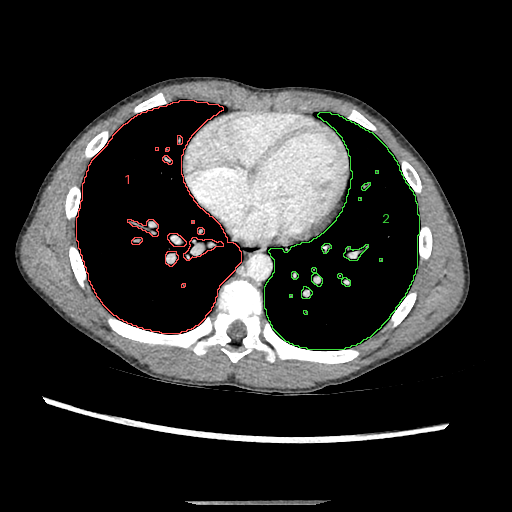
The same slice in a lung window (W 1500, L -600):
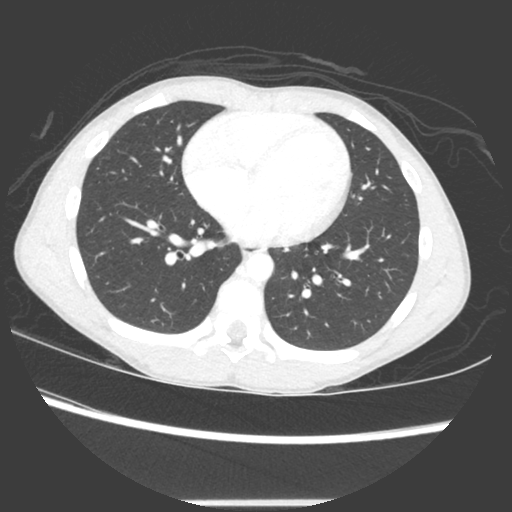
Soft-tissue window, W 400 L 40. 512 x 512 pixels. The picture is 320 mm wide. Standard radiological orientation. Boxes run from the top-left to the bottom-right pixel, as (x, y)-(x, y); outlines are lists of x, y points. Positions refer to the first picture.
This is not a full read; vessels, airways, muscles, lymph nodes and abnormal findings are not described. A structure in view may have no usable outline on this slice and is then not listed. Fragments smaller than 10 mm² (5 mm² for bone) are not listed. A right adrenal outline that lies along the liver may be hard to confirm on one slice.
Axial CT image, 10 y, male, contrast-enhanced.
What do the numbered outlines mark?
1: right lung
2: left lung
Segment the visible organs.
- Vertebral canal: (228, 321)-(246, 339)
- Right lung: outline (179, 100) (223, 107) (187, 142) (181, 156) (181, 173) (193, 199) (220, 224) (227, 241) (239, 247) (241, 262) (219, 286) (211, 310) (198, 325) (180, 333) (161, 333) (119, 319) (96, 296) (78, 248) (76, 217) (88, 165) (112, 135) (137, 114) with a hole (128, 219) (142, 225) (152, 219) (158, 225) (158, 234) (153, 236) (133, 226) with a hole (170, 233) (176, 233) (186, 243) (174, 246) (167, 238) with a hole (193, 237) (220, 241) (223, 245) (187, 260) (183, 254) with a hole (168, 251) (175, 251) (178, 256) (171, 266) (165, 262)
- Left lung: outline (319, 112) (338, 114) (358, 124) (387, 147) (415, 195) (419, 215) (417, 268) (405, 296) (370, 337) (344, 349) (307, 349) (285, 341) (272, 328) (264, 308) (264, 286) (274, 271) (274, 260) (268, 250) (282, 248) (286, 252) (291, 246) (308, 242) (322, 233) (342, 210) (350, 187) (352, 172) (348, 150) (336, 131) (317, 116) with a hole (366, 244) (368, 246) (356, 260) (343, 255) (348, 246) (353, 250) with a hole (314, 273) (322, 279) (319, 286) (311, 280) with a hole (304, 286) (312, 292) (308, 298) (301, 296)
- Heart: outline (234, 110) (311, 115) (331, 128) (341, 140) (348, 159) (347, 188) (339, 208) (317, 235) (281, 245) (236, 241) (190, 190) (183, 175) (183, 155) (188, 143) (209, 121)
- Esophagus: (241, 244)-(266, 254)
- Bone: (65, 187)-(80, 218); outline (71, 247) (75, 248) (79, 254) (85, 271) (83, 286) (80, 285) (76, 279) (71, 267) (69, 259) (69, 250); outline (104, 131) (107, 132) (107, 139) (103, 146) (93, 155) (89, 157) (86, 156) (85, 149) (87, 145) (98, 134); outline (207, 318) (209, 318) (211, 322) (210, 331) (199, 337) (187, 347) (170, 345) (166, 343) (150, 344) (137, 340) (132, 340) (116, 332) (108, 321) (110, 319) (114, 319) (135, 328) (148, 332) (153, 332) (156, 334) (179, 335) (195, 329); outline (159, 93) (162, 94) (165, 103) (155, 105) (142, 111) (137, 112) (134, 110) (136, 106); outline (237, 280) (247, 282) (259, 293) (260, 312) (256, 315) (260, 327) (258, 339) (273, 353) (273, 361) (268, 359) (268, 352) (262, 349) (252, 348) (236, 362) (233, 362) (222, 351) (222, 348) (224, 348) (230, 352) (241, 353) (247, 349) (243, 343) (247, 335) (247, 328) (239, 318) (228, 325) (225, 332) (229, 341) (225, 345) (218, 343) (207, 345) (203, 348) (205, 352) (199, 355) (194, 351) (199, 342) (206, 342) (215, 334) (214, 322) (218, 316) (217, 309) (224, 287); outline (266, 324) (269, 325) (272, 331) (281, 340) (297, 348) (320, 352) (353, 350) (356, 351) (358, 354) (349, 361) (337, 364) (326, 364) (294, 358) (282, 359) (279, 356) (275, 347) (264, 336) (263, 331); (349, 110)-(375, 130); outline (411, 293) (414, 293) (416, 295) (413, 305) (405, 317) (398, 324) (394, 325) (392, 316) (404, 299); outline (405, 161) (415, 170) (420, 179) (421, 190) (419, 192) (414, 190) (402, 171) (402, 163); (419, 227)-(432, 258)
- Body surface (skin): outline (193, 76) (226, 78) (260, 88) (332, 90) (363, 102) (384, 118) (417, 152) (437, 180) (463, 237) (469, 269) (468, 290) (451, 319) (416, 347) (350, 381) (312, 393) (286, 395) (255, 393) (223, 385) (194, 387) (155, 379) (77, 329) (51, 307) (25, 280) (16, 260) (18, 236) (47, 174) (71, 142) (105, 111) (153, 84)